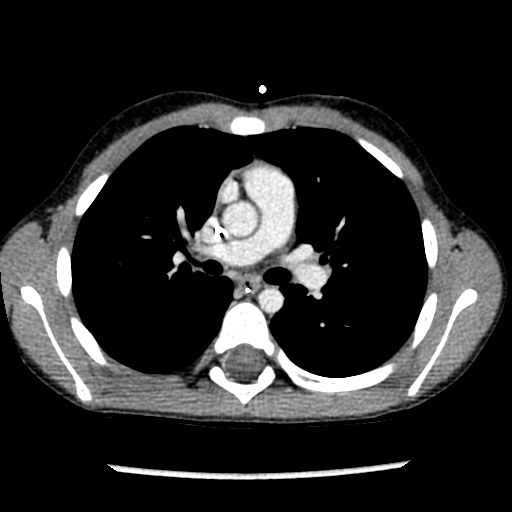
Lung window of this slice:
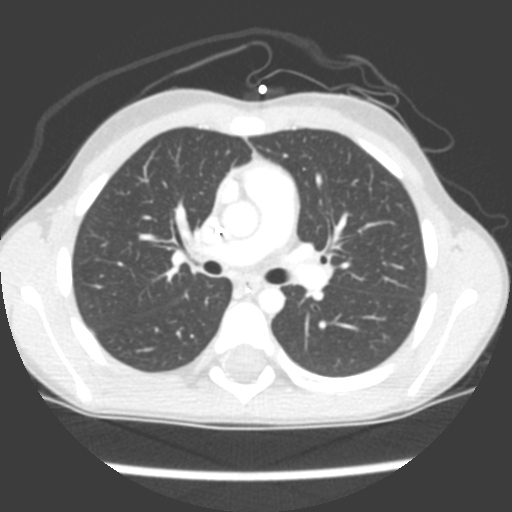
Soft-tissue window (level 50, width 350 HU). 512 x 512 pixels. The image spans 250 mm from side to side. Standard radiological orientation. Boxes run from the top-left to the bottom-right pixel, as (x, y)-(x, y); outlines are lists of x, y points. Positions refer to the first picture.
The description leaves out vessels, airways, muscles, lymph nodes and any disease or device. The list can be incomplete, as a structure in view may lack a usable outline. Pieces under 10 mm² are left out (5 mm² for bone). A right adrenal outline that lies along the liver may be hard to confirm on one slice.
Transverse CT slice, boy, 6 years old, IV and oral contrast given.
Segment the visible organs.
[{"structure": "right lung", "location": ["outline (184, 126) (240, 136) (239, 145) (245, 162) (232, 167) (221, 180) (211, 212) (199, 227) (191, 230) (186, 210) (181, 203) (177, 205) (174, 217) (182, 248) (174, 249) (172, 265) (164, 274) (169, 281) (182, 264) (188, 264) (193, 274) (200, 272) (212, 278) (229, 279) (231, 298) (215, 334) (192, 361) (168, 371) (142, 371) (113, 357) (84, 322) (72, 284) (72, 255) (82, 219) (111, 176) (151, 138) with a hole (141, 233) (150, 233) (157, 240) (141, 240)", "(204, 260)-(221, 273)"]},
{"structure": "heart", "location": ["outline (257, 160) (276, 166) (293, 183) (297, 195) (296, 227) (290, 244) (274, 262) (259, 269) (239, 271) (214, 253) (203, 230) (225, 179) (237, 168)"]},
{"structure": "spinal canal", "location": ["(228, 345)-(264, 382)"]},
{"structure": "esophagus", "location": ["(236, 275)-(257, 297)"]},
{"structure": "left lung", "location": ["outline (298, 128) (332, 130) (351, 139) (400, 181) (419, 221) (426, 269) (425, 290) (417, 318) (403, 342) (386, 359) (352, 375) (333, 377) (305, 369) (289, 357) (270, 326) (286, 301) (281, 286) (298, 284) (305, 289) (305, 296) (314, 300) (324, 296) (322, 290) (334, 271) (330, 262) (331, 250) (340, 247) (340, 233) (348, 215) (345, 213) (339, 219) (325, 246) (320, 251) (316, 250) (308, 241) (301, 241) (296, 233) (300, 200) (292, 176) (255, 149) (251, 158) (243, 162) (243, 140)", "(265, 268)-(287, 283)"]},
{"structure": "skeleton", "location": ["outline (24, 286) (30, 286) (38, 293) (42, 301) (43, 312) (47, 325) (64, 357) (88, 389) (90, 395) (90, 398) (88, 400) (83, 400) (77, 394) (75, 384) (76, 382) (56, 351) (48, 335) (48, 332) (40, 313) (33, 305) (25, 301) (22, 297) (21, 289)", "(56, 249)-(71, 294)", "outline (73, 319) (77, 320) (91, 334) (103, 358) (103, 363) (97, 362) (80, 343) (72, 328)", "outline (104, 175) (106, 176) (105, 181) (90, 204) (81, 213) (77, 213) (76, 207) (81, 195) (92, 183)", "outline (213, 367) (219, 368) (222, 371) (224, 377) (228, 381) (242, 385) (255, 384) (258, 381) (259, 376) (267, 367) (271, 368) (274, 376) (270, 383) (263, 389) (253, 395) (245, 403) (242, 403) (233, 393) (222, 387) (211, 378) (210, 371)", "(215, 303)-(273, 354)", "(231, 117)-(264, 134)", "outline (280, 351) (298, 368) (325, 378) (346, 378) (364, 374) (386, 366) (388, 366) (390, 370) (386, 376) (377, 383) (362, 388) (337, 392) (311, 390) (297, 384) (290, 377) (279, 361) (278, 356)", "outline (361, 141) (370, 144) (386, 155) (399, 167) (401, 175) (398, 176) (392, 172) (369, 152) (361, 144)", "outline (467, 289) (472, 289) (475, 291) (477, 294) (475, 301) (467, 305) (457, 314) (452, 322) (444, 344) (431, 367) (421, 381) (417, 391) (414, 394) (409, 394) (409, 389) (427, 365) (440, 343) (447, 328) (453, 307) (457, 299)", "outline (432, 295) (436, 297) (436, 306) (431, 323) (422, 339) (414, 345) (416, 324) (418, 318) (424, 304)", "(422, 221)-(437, 265)"]},
{"structure": "outer skin contour", "location": ["outline (179, 90) (209, 92) (248, 104) (269, 104) (298, 94) (346, 96) (379, 108) (410, 135) (445, 192) (493, 241) (510, 276) (510, 293) (493, 332) (458, 379) (420, 405) (375, 419) (285, 427) (93, 413) (70, 403) (32, 373) (20, 354) (1, 303) (1, 235) (57, 185) (87, 141) (110, 118) (137, 102)"]}]